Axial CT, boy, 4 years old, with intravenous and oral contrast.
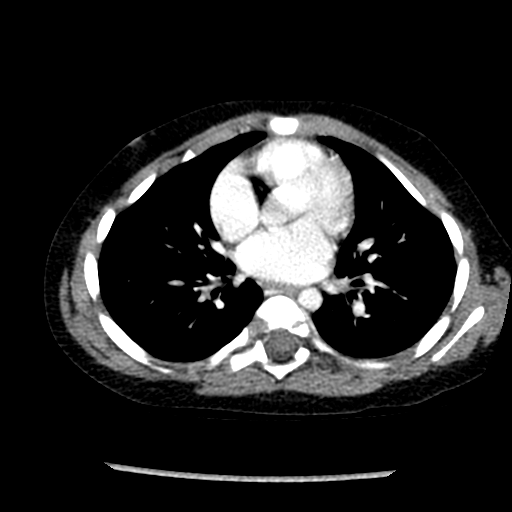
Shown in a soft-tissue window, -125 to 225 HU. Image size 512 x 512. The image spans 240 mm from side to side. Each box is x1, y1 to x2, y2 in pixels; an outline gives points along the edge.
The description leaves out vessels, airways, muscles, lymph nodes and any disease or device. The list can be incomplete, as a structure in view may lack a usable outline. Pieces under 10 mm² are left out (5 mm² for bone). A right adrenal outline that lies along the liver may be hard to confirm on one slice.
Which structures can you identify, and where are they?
Vertebral canal: x1=269 y1=333 x2=296 y2=360
Right lung: outline [246, 134, 259, 137, 224, 164, 209, 188, 207, 213, 215, 235, 211, 235, 196, 219, 191, 221, 191, 228, 198, 238, 195, 247, 201, 255, 212, 266, 229, 263, 231, 270, 207, 271, 203, 277, 193, 279, 175, 276, 162, 279, 169, 290, 189, 290, 192, 293, 190, 299, 194, 299, 196, 304, 208, 304, 180, 335, 190, 330, 198, 320, 206, 317, 208, 321, 223, 310, 226, 307, 222, 298, 224, 292, 235, 292, 248, 280, 259, 289, 261, 299, 238, 333, 210, 353, 193, 359, 160, 357, 127, 332, 104, 300, 100, 286, 104, 244, 115, 220, 161, 178, 211, 148] with a hole [161, 240, 174, 243, 184, 253, 168, 250, 160, 244]; x1=209 y1=256 x2=222 y2=261; area 40.5 cm²
Left lung: outline [329, 138, 356, 146, 380, 162, 441, 223, 451, 244, 455, 274, 444, 307, 417, 340, 387, 355, 346, 353, 321, 335, 313, 319, 324, 302, 334, 296, 343, 298, 354, 319, 366, 317, 365, 296, 373, 294, 382, 285, 368, 271, 350, 276, 341, 275, 336, 270, 340, 250, 355, 222, 356, 208, 352, 174, 340, 154, 326, 143] with a hole [370, 236, 375, 238, 370, 250, 378, 255, 371, 263, 366, 260, 365, 253, 352, 255, 356, 245]; area 37.1 cm²
Heart: outline [279, 137, 306, 139, 329, 148, 341, 158, 351, 181, 353, 212, 349, 228, 337, 248, 331, 269, 321, 280, 313, 283, 271, 281, 243, 273, 223, 253, 222, 241, 210, 211, 212, 187, 222, 170, 256, 144]; area 36.9 cm²
Esophagus: x1=260 y1=281 x2=299 y2=299
Bone: x1=84 y1=253 x2=98 y2=298; x1=97 y1=209 x2=114 y2=241; outline [100, 315, 109, 318, 143, 351, 144, 357, 147, 362, 146, 363, 135, 359, 125, 352, 108, 335, 102, 326, 100, 321]; x1=128 y1=174 x2=154 y2=202; x1=155 y1=366 x2=168 y2=373; x1=184 y1=150 x2=194 y2=160; outline [246, 328, 248, 333, 247, 340, 245, 343, 243, 345, 235, 347, 217, 363, 212, 364, 211, 359, 213, 356, 236, 338]; outline [257, 341, 260, 341, 263, 346, 267, 358, 266, 364, 268, 366, 283, 366, 294, 362, 296, 360, 295, 354, 300, 348, 306, 349, 309, 353, 303, 362, 285, 373, 280, 378, 278, 378, 272, 372, 265, 368, 265, 365, 259, 360, 254, 360, 237, 370, 233, 370, 230, 362, 231, 358, 233, 356, 243, 354, 251, 350, 255, 346]; outline [279, 295, 285, 296, 292, 300, 303, 312, 306, 318, 303, 321, 298, 320, 291, 326, 293, 328, 296, 328, 301, 324, 306, 324, 308, 329, 306, 335, 302, 336, 293, 333, 284, 327, 270, 329, 268, 323, 257, 314, 259, 308, 264, 302, 271, 297]; x1=270 y1=118 x2=298 y2=134; x1=316 y1=341 x2=330 y2=350; x1=363 y1=363 x2=384 y2=367; outline [381, 158, 389, 162, 410, 182, 422, 196, 425, 201, 425, 204, 421, 203, 411, 194]; outline [444, 317, 448, 318, 448, 324, 443, 333, 428, 350, 417, 356, 416, 351, 422, 339]; outline [480, 306, 483, 308, 483, 315, 481, 318, 468, 328, 448, 348, 443, 355, 436, 360, 432, 359, 435, 354, 453, 339, 470, 314]; x1=441 y1=213 x2=463 y2=253; outline [462, 259, 465, 259, 468, 263, 468, 278, 466, 287, 460, 300, 457, 305, 452, 309, 455, 299, 455, 280, 458, 266]
Body surface (skin): outline [239, 99, 324, 99, 363, 106, 420, 132, 450, 160, 496, 227, 510, 240, 511, 246, 510, 303, 489, 358, 474, 378, 431, 399, 404, 407, 343, 415, 260, 415, 162, 408, 137, 403, 98, 383, 64, 353, 46, 317, 44, 271, 54, 234, 76, 197, 117, 152, 138, 136, 193, 110]